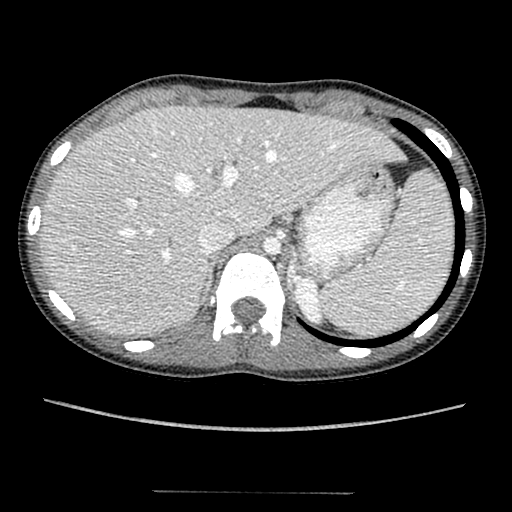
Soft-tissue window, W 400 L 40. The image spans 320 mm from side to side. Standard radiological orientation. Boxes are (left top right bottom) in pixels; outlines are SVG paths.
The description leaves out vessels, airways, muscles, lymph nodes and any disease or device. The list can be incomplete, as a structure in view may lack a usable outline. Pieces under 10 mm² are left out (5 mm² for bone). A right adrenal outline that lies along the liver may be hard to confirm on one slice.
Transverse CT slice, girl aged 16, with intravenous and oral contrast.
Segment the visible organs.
- Liver: outline M170 106L261 108L343 120L381 132L398 147L405 159L373 161L346 171L296 209L277 215L263 228L215 249L205 265L195 310L185 321L146 335L107 333L79 316L56 290L46 272L40 245L46 198L63 163L86 139L135 112Z; area 187.6 cm²
- Right adrenal: (200 261 213 304)
- Vertebral canal: (233 298 263 322)
- Left adrenal: outline M292 248H294L296 252V264L301 272L297 273L292 270L291 271L293 292L290 293L287 285V273L291 260L290 251Z; area 1.2 cm²
- Left kidney: (296 278 322 324); area 3.6 cm²
- Stomach: outline M376 166L389 172L395 187L393 212L379 243L354 266L326 279L310 278L300 265L297 243L298 226L304 210L336 180L357 170Z; area 30.8 cm²
- Spleen: outline M423 167L431 168L440 179L453 217L452 255L439 293L418 317L393 331L360 335L335 326L322 311L319 299L322 289L361 267L373 256L392 226L408 178Z; area 48.2 cm²
- Left lung: outline M414 324L415 325L411 330L403 336L394 341H390L382 345H372L365 347L357 344H343L340 342L332 341L328 338L339 339L341 341L375 340L377 338H383L385 336H391L397 332H401Z; outline M397 120L406 122L418 130L445 157L457 183L459 205L463 213V252L459 260L457 274L452 287L442 303L430 313L431 308L442 295L452 275L454 255L456 253V214L454 212L452 194L440 168L423 147H421L405 131L395 125L394 123Z; area 8.9 cm²
- Bone: (27 206 40 234); outline M49 290H53L64 301L72 311L74 319L71 320L54 305L50 299L48 291Z; outline M67 141L70 143V148L62 160L53 165L51 163V157L53 153L57 148Z; (124 340 153 352); outline M246 252L264 257L273 266L284 295L280 336L275 345L271 344L273 336L268 331L264 332L259 323L266 312L265 305L252 295L240 297L230 306L234 316V321L230 325L233 328L241 326L242 330L227 334L221 332L219 339L213 338L217 303L215 301L211 303V299L212 297L216 299V290L228 262L236 254Z; (340 347 370 358); outline M434 314H437L438 316L434 324L425 333L418 337H415L414 333L417 328L425 320Z; outline M426 129H432L440 134L447 141L451 149V155L449 157L446 156L426 134Z; (460 188 472 211); (460 250 472 276)
- Body surface (skin): outline M168 74L251 82L349 80L399 98L438 121L468 159L479 185L485 214V249L479 279L469 303L450 331L423 355L389 371L328 383L277 381L244 373L192 379L152 377L104 361L67 339L41 312L22 272L18 222L26 186L45 148L72 122L120 90L136 82Z